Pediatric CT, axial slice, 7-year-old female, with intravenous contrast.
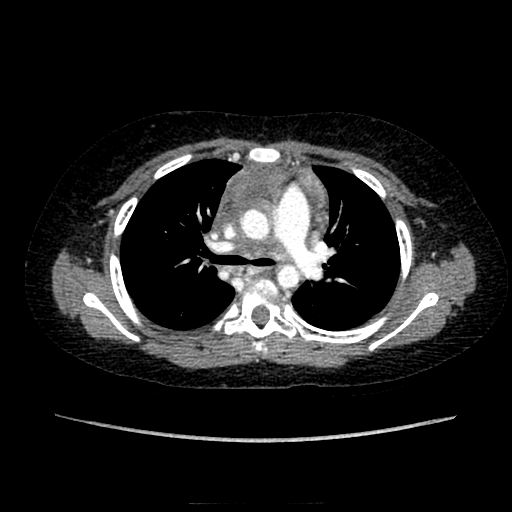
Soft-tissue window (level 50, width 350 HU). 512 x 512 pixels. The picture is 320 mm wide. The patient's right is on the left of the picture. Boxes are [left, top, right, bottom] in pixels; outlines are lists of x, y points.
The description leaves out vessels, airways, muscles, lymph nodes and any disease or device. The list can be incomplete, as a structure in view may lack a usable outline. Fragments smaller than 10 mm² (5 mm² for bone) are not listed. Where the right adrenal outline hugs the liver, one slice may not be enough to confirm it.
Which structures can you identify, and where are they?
Spinal canal: [252, 306, 268, 325]. Right lung at outline 213,159 236,164 238,169 225,182 214,214 208,208 205,211 211,223 201,234 203,243 214,254 239,256 245,261 238,264 213,263 202,257 197,270 214,267 217,277 233,289 232,299 218,315 203,325 189,329 166,327 147,317 126,287 120,262 122,237 140,200 160,178 188,164 with a hole 198,207 202,215 200,224 195,215; 53.7 cm². Left lung: outline 316,166 342,170 368,186 389,214 399,247 399,272 389,299 366,320 346,329 325,329 313,325 292,303 294,294 305,282 312,286 332,280 325,276 324,267 337,252 325,241 326,235 336,229 338,221 330,222 330,198 314,170 with a hole 336,276 344,278 347,283 334,281; 40.7 cm². Esophagus at [230, 267, 258, 276]. Bones at outline 87,293 92,293 119,323 128,332 136,336 138,339 134,340 124,334 101,310 86,305 83,300 83,297; outline 113,256 119,263 125,291 136,317 135,321 130,318 122,309 114,293 110,275 110,260; outline 133,198 136,200 135,206 125,226 117,234 114,231 114,224 116,218 123,205; outline 187,155 190,157 182,165 176,167 163,175 158,177 155,176 156,172 164,165; outline 254,293 264,300 252,309 250,316 260,330 264,328 270,318 270,311 266,304 277,306 283,319 285,318 283,313 285,306 288,305 307,324 330,332 356,330 378,321 381,321 381,324 368,336 350,343 306,339 297,328 291,337 275,331 262,337 253,336 247,331 226,333 224,327 226,322 232,322 239,318 242,314 244,300; [226, 304, 237, 317]; outline 257,148 271,149 276,151 279,155 273,161 259,161 250,156 250,152; outline 354,170 361,170 373,176 380,183 385,194 383,196 380,195 357,176; outline 431,292 436,294 438,297 437,301 433,305 422,309 406,326 373,349 370,349 369,347 374,342 380,340 398,328 416,309 424,296; outline 399,221 402,222 406,227 411,244 411,260 409,269 405,276 403,274 400,244 396,228 397,223. Skin surface at outline 176,110 211,110 259,116 351,112 391,122 419,136 457,169 501,245 510,266 510,293 498,317 474,344 454,358 405,379 363,387 177,389 113,375 71,356 41,329 26,298 24,267 34,226 62,174 92,144 129,122.